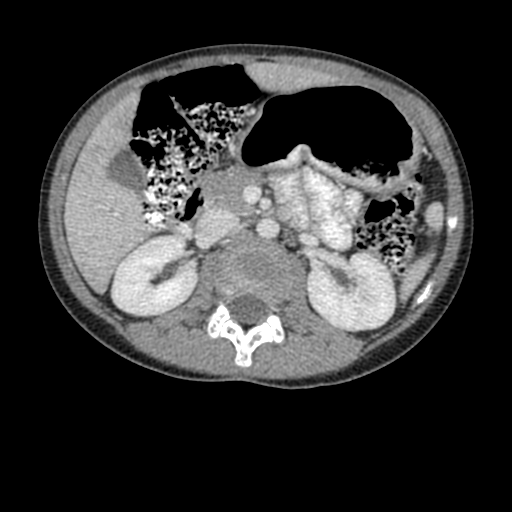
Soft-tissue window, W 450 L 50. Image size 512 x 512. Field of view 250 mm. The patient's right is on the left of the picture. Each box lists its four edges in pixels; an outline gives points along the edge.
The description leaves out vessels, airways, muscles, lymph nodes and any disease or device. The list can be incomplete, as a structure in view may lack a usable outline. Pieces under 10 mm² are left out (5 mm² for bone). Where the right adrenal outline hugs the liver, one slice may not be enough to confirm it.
Axial CT image, 7-year-old girl, with intravenous and oral contrast.
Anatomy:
- Liver: outline (137, 91) (139, 102) (128, 142) (109, 155) (105, 169) (132, 197) (141, 201) (144, 231) (118, 261) (105, 293) (100, 295) (89, 285) (70, 251) (63, 226) (65, 199) (85, 140) (116, 104); left=245, top=62, right=337, bottom=92
- Gallbladder: left=110, top=148, right=146, bottom=189
- Right kidney: outline (164, 235) (177, 236) (182, 241) (183, 249) (178, 257) (162, 263) (154, 270) (157, 281) (167, 279) (179, 264) (187, 263) (196, 269) (193, 291) (183, 301) (154, 316) (142, 317) (118, 309) (112, 301) (111, 289) (119, 264) (141, 243)
- Large intestine: outline (228, 64) (239, 65) (253, 84) (264, 92) (262, 102) (239, 137) (236, 158) (232, 163) (203, 175) (188, 188) (181, 205) (171, 217) (151, 224) (144, 200) (148, 173) (132, 145) (143, 89) (150, 82) (172, 74); outline (418, 168) (426, 172) (428, 179) (421, 202) (421, 232) (410, 260) (403, 270) (396, 272) (377, 252) (354, 247) (358, 221) (372, 199) (391, 194) (407, 185)
- Duodenum: outline (197, 186) (199, 187) (201, 196) (203, 198) (203, 203) (192, 220) (188, 222) (179, 221) (176, 219) (175, 215) (184, 205) (192, 190)
- Pancreas: left=201, top=167, right=263, bottom=214
- Spinal canal: left=228, top=293, right=265, bottom=323
- Stomach: outline (351, 82) (368, 84) (387, 93) (413, 120) (420, 144) (402, 182) (390, 187) (366, 184) (315, 158) (305, 144) (263, 167) (244, 163) (240, 153) (242, 138) (268, 98)
- Small intestine: outline (296, 166) (309, 167) (335, 182) (358, 188) (365, 193) (366, 198) (355, 220) (348, 249) (334, 249) (307, 232) (282, 223) (270, 172)
- Left kidney: outline (360, 252) (373, 255) (383, 264) (393, 283) (395, 296) (391, 313) (383, 322) (373, 328) (356, 331) (331, 321) (312, 305) (308, 296) (308, 274) (311, 266) (324, 266) (332, 272) (339, 286) (349, 289) (355, 282) (349, 259)
- Spleen: outline (432, 202) (439, 202) (443, 208) (443, 219) (437, 237) (435, 253) (420, 283) (411, 296) (405, 302) (403, 302) (400, 292) (402, 281) (408, 267) (416, 260) (425, 257) (432, 249) (433, 234) (426, 221) (427, 209)
- Skeleton: outline (220, 306) (223, 306) (228, 311) (229, 318) (237, 324) (243, 332) (248, 332) (256, 326) (261, 325) (271, 315) (277, 317) (283, 332) (283, 338) (279, 342) (273, 340) (261, 343) (252, 351) (250, 355) (251, 363) (248, 366) (238, 365) (235, 361) (237, 352) (234, 344) (226, 337) (219, 335) (211, 337) (208, 333) (210, 319)
- Outer skin contour: outline (238, 43) (324, 50) (392, 74) (417, 89) (436, 107) (463, 157) (471, 188) (473, 235) (461, 283) (440, 319) (418, 343) (394, 361) (356, 379) (319, 387) (286, 389) (239, 381) (194, 381) (159, 373) (118, 355) (83, 329) (58, 299) (44, 269) (38, 237) (42, 178) (58, 137) (80, 106) (111, 80) (142, 64) (195, 48)